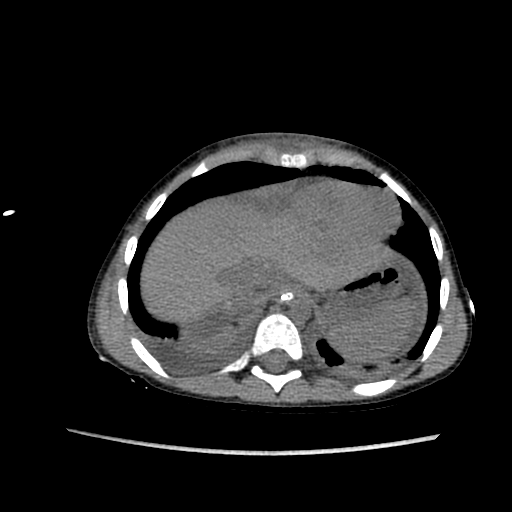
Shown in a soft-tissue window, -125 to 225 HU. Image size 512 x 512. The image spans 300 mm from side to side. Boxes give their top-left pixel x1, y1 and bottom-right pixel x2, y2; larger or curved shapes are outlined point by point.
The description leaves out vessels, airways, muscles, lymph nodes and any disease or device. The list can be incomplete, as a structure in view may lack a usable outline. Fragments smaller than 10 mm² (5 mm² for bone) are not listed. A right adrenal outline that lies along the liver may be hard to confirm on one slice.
Pediatric CT, axial slice, girl aged 8.
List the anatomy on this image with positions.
- Spinal canal: x1=263 y1=351 x2=287 y2=372
- Right lung: outline [232, 162, 255, 162, 295, 168, 299, 174, 283, 181, 206, 197, 174, 214, 163, 224, 143, 255, 138, 289, 139, 298, 148, 315, 157, 322, 173, 326, 175, 335, 162, 337, 148, 333, 134, 320, 128, 302, 128, 272, 138, 241, 173, 192, 190, 179]
- Left lung: x1=320 y1=343 x2=340 y2=363; outline [333, 166, 338, 166, 340, 168, 350, 168, 352, 170, 362, 170, 370, 174, 379, 182, 377, 184, 374, 184, 359, 183, 357, 181, 348, 181, 346, 179, 341, 179, 339, 177, 333, 177, 322, 169, 324, 167, 331, 168]; outline [402, 201, 409, 205, 427, 229, 439, 273, 439, 306, 437, 308, 435, 324, 420, 353, 416, 356, 411, 356, 411, 352, 420, 341, 426, 329, 430, 301, 426, 282, 416, 262, 391, 245, 392, 239, 407, 221, 402, 215]
- Heart: outline [324, 179, 388, 189, 399, 205, 399, 226, 374, 244, 344, 253, 319, 251, 284, 217, 283, 209, 297, 188]
- Esophagus: x1=273 y1=288 x2=302 y2=306
- Liver: outline [216, 198, 234, 200, 285, 220, 321, 254, 345, 255, 382, 245, 390, 249, 397, 259, 325, 289, 307, 285, 264, 261, 239, 261, 216, 276, 231, 290, 220, 304, 184, 319, 155, 317, 146, 307, 141, 287, 143, 265, 152, 244, 177, 215]
- Spleen: outline [407, 296, 415, 297, 417, 301, 416, 323, 408, 341, 395, 353, 378, 360, 359, 360, 339, 351, 328, 339, 327, 331, 332, 326]
- Stomach: outline [389, 265, 399, 266, 405, 274, 403, 289, 397, 297, 334, 323, 329, 324, 324, 320, 323, 304, 331, 291, 368, 272]
- Bones: x1=118 y1=279 x2=127 y2=312; x1=124 y1=237 x2=136 y2=263; outline [132, 339, 136, 339, 139, 341, 148, 353, 159, 364, 159, 366, 166, 376, 163, 376, 154, 371, 136, 353, 132, 346]; x1=146 y1=194 x2=165 y2=218; x1=192 y1=164 x2=206 y2=175; x1=224 y1=357 x2=246 y2=371; outline [255, 366, 257, 366, 265, 374, 277, 376, 285, 375, 295, 370, 298, 370, 300, 372, 300, 375, 296, 378, 288, 380, 276, 391, 269, 382, 258, 377, 252, 372, 252, 369]; x1=253 y1=315 x2=301 y2=358; x1=281 y1=154 x2=305 y2=165; x1=354 y1=380 x2=394 y2=395; outline [383, 174, 390, 178, 405, 192, 409, 198, 409, 201, 396, 193, 388, 185, 381, 177]; x1=423 y1=326 x2=441 y2=359; x1=430 y1=229 x2=442 y2=258; x1=440 y1=279 x2=449 y2=307
- Skin surface: outline [256, 132, 298, 132, 348, 142, 394, 166, 429, 201, 445, 229, 473, 305, 473, 331, 469, 345, 461, 362, 444, 379, 408, 395, 371, 405, 276, 409, 213, 403, 166, 393, 127, 375, 96, 352, 86, 323, 92, 287, 112, 243, 134, 207, 161, 178, 197, 150, 219, 140]